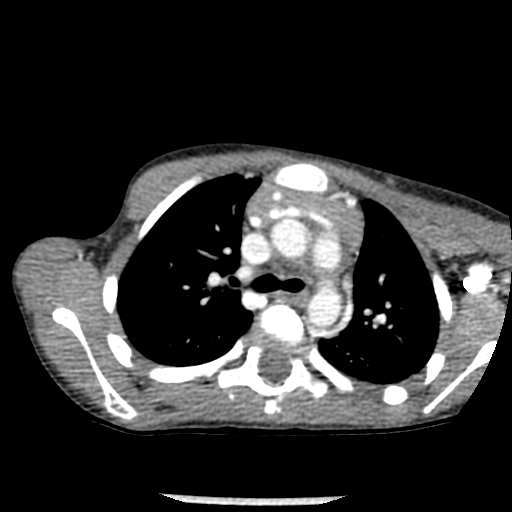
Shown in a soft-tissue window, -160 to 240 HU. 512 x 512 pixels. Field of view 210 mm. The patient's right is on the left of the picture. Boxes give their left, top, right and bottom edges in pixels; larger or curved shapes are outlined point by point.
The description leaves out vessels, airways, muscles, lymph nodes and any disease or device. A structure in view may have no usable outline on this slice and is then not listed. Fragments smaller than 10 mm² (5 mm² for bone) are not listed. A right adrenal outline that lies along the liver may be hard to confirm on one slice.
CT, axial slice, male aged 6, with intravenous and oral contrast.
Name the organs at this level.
Spinal canal, right lung, left lung, thymus and esophagus.
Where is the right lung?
Outline (229, 174) (257, 182) (245, 205) (239, 260) (232, 273) (238, 282) (241, 303) (252, 315) (251, 323) (226, 352) (211, 360) (189, 365) (159, 363) (142, 354) (124, 330) (117, 308) (121, 275) (137, 246) (174, 203) (196, 186) with a hole (212, 272) (217, 272) (224, 279) (217, 286) (208, 282).
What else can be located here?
Spinal canal: left=259, top=350, right=290, bottom=380
Left lung: outline (371, 202) (385, 209) (410, 240) (427, 274) (437, 310) (437, 332) (425, 362) (406, 376) (387, 382) (374, 381) (337, 365) (320, 349) (323, 340) (331, 340) (341, 334) (356, 311) (354, 275) (366, 231) (365, 207) with a hole (386, 299) (392, 303) (387, 312) (394, 326) (392, 330) (373, 330) (365, 326) (361, 310) (369, 306) (381, 311)
Thymus: outline (264, 183) (316, 194) (354, 210) (359, 215) (362, 224) (359, 247) (354, 251) (350, 249) (346, 244) (343, 233) (326, 216) (317, 212) (312, 212) (306, 216) (292, 206) (276, 207) (269, 213) (265, 221) (252, 225) (246, 216) (246, 209) (253, 195)
Esophagus: left=278, top=292, right=308, bottom=306
Bones: outline (60, 307) (66, 308) (74, 313) (80, 325) (81, 332) (91, 356) (98, 369) (115, 392) (133, 409) (136, 413) (134, 416) (128, 419) (116, 415) (108, 410) (105, 405) (106, 396) (85, 347) (69, 328) (58, 323) (53, 318) (53, 312); left=103, top=276, right=117, bottom=312; left=107, top=334, right=131, bottom=366; outline (192, 179) (196, 180) (195, 183) (179, 196) (157, 218) (147, 231) (140, 236) (140, 230) (152, 211) (176, 188); outline (238, 341) (240, 341) (242, 344) (241, 353) (237, 357) (226, 360) (210, 375) (196, 375) (191, 379) (181, 382) (158, 381) (150, 375) (150, 372) (156, 368) (190, 367) (212, 362) (227, 354); outline (251, 347) (257, 347) (261, 350) (256, 367) (257, 375) (265, 384) (271, 387) (282, 386) (291, 374) (293, 367) (292, 361) (299, 359) (309, 374) (310, 381) (312, 383) (317, 382) (324, 384) (326, 386) (325, 392) (316, 397) (311, 391) (299, 385) (290, 391) (283, 392) (279, 399) (276, 394) (264, 395) (248, 385) (236, 384) (221, 387) (218, 382) (220, 373) (222, 371) (241, 367) (246, 361) (248, 350); left=261, top=305, right=303, bottom=344; left=264, top=400, right=279, bottom=413; left=276, top=164, right=327, bottom=191; outline (313, 348) (315, 348) (317, 353) (329, 365) (350, 382) (352, 388) (350, 390) (343, 390) (339, 388) (326, 375) (314, 366) (308, 357); left=384, top=385, right=406, bottom=404; outline (490, 341) (494, 342) (494, 347) (490, 353) (490, 357) (483, 364) (476, 367) (465, 375) (452, 390) (426, 413) (424, 409) (467, 369) (483, 345); left=425, top=353, right=444, bottom=383; left=433, top=275, right=452, bottom=320
Skin surface: outline (220, 142) (274, 145) (350, 160) (464, 194) (510, 219) (511, 282) (507, 300) (510, 307) (481, 376) (455, 412) (425, 427) (386, 433) (190, 429) (142, 435) (120, 431) (103, 423) (74, 403) (57, 385) (31, 343) (14, 294) (13, 272) (20, 255) (30, 245) (45, 238) (81, 237) (100, 231) (114, 218) (131, 180) (148, 162) (177, 149)